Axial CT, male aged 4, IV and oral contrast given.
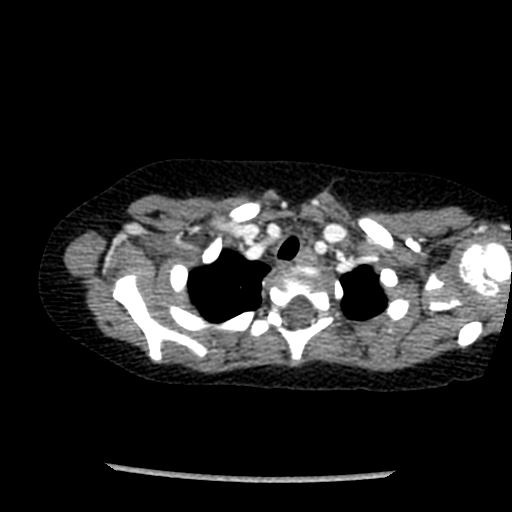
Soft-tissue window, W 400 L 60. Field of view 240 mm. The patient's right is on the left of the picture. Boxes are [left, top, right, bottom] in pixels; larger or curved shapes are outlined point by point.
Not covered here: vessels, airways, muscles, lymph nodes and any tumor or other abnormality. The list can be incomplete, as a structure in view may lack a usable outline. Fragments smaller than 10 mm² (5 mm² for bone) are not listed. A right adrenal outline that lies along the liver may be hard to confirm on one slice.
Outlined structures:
Spinal canal at [284, 299, 314, 328]. Right lung: outline 224,252 231,252 245,262 259,262 266,266 267,270 259,280 259,300 256,306 243,309 226,319 213,321 202,312 192,296 190,275 215,264. Left lung: [340, 265, 385, 319]. Esophagus at [295, 246, 319, 265]. Bones: outline 127,275 135,276 135,285 150,317 161,326 183,334 200,344 206,350 202,356 198,355 186,345 169,339 163,339 160,342 159,350 161,357 158,360 154,359 149,354 150,349 143,330 134,321 126,307 113,296 116,282; [170, 265, 187, 291]; outline 171,306 175,306 189,312 201,319 207,325 197,330 186,329 177,323 173,318 170,313; [202, 238, 221, 262]; [218, 312, 253, 330]; [230, 203, 259, 222]; outline 274,308 276,309 276,313 281,319 281,323 279,326 290,332 309,328 321,318 330,317 332,320 329,324 314,334 304,344 300,357 298,359 294,359 292,357 292,352 288,341 276,325 270,323 267,329 259,335 253,335 251,332 252,325 254,322 257,320 266,320 269,313; outline 287,279 297,281 301,284 308,286 311,293 325,292 329,304 327,309 321,310 317,308 311,300 302,293 294,295 283,306 276,305 271,299 270,290 273,287 275,287 281,291 285,291 286,283 284,280; [335, 281, 342, 298]; outline 364,218 373,220 389,233 393,243 391,248 387,248 369,241 368,235 359,224 359,221; [380, 268, 397, 286]; [387, 299, 408, 320]; [426, 274, 443, 290]; [430, 299, 459, 310]; [458, 321, 481, 345]; [460, 243, 510, 295]. The skin surface is at outline 175,158 302,160 358,169 420,172 452,180 499,203 510,213 510,303 484,367 465,381 415,391 304,391 177,385 151,381 130,373 74,340 49,316 39,292 40,262 52,231 74,208 127,174 153,162.